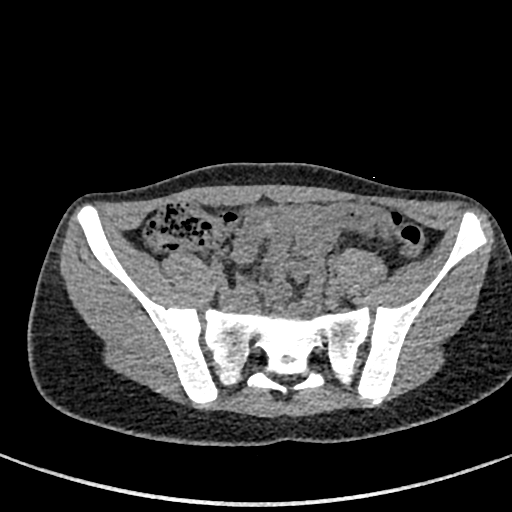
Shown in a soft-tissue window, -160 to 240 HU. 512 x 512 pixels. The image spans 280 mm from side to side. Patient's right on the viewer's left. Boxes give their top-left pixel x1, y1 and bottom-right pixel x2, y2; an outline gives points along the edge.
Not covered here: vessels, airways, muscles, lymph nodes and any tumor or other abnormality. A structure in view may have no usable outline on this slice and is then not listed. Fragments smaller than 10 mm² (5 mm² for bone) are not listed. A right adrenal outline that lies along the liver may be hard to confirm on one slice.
CT, axial slice, 13-year-old female.
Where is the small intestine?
Outline [267, 201, 281, 204, 370, 201, 383, 207, 380, 217, 391, 241, 385, 242, 364, 233, 343, 232, 327, 259, 320, 311, 294, 312, 242, 306, 219, 290, 210, 261, 236, 236, 243, 224, 243, 210].
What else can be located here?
- Large intestine: outline [178, 200, 195, 202, 209, 213, 235, 209, 241, 214, 240, 223, 235, 232, 214, 253, 194, 251, 156, 253, 149, 250, 142, 239, 141, 231, 144, 223, 161, 204]; outline [390, 207, 395, 208, 401, 212, 409, 221, 417, 224, 422, 229, 424, 241, 421, 249, 417, 254, 413, 256, 405, 256, 400, 253, 396, 241, 384, 224, 384, 213]
- Bones: outline [86, 206, 97, 212, 105, 238, 116, 259, 148, 299, 166, 310, 195, 310, 200, 325, 198, 345, 217, 391, 211, 401, 199, 403, 190, 398, 181, 383, 164, 339, 142, 303, 94, 255, 77, 218]; outline [364, 307, 368, 309, 369, 316, 367, 332, 357, 346, 352, 372, 346, 382, 333, 368, 326, 344, 314, 345, 306, 357, 305, 369, 293, 373, 268, 369, 269, 356, 261, 346, 254, 344, 240, 364, 241, 376, 225, 383, 217, 371, 214, 351, 206, 342, 205, 316, 209, 309, 271, 319, 310, 321]; outline [257, 373, 262, 373, 271, 381, 284, 387, 285, 391, 275, 388, 258, 387, 253, 384, 249, 385, 247, 382, 249, 378]; x1=295 y1=373 x2=323 y2=389; outline [467, 212, 479, 220, 486, 240, 450, 267, 429, 294, 405, 334, 389, 391, 378, 403, 373, 403, 371, 398, 362, 397, 358, 387, 371, 349, 377, 309, 398, 308, 408, 304, 437, 277, 450, 256, 462, 219]
- Skin surface: outline [232, 162, 314, 164, 402, 188, 456, 192, 479, 202, 490, 212, 510, 242, 510, 382, 470, 407, 437, 421, 379, 437, 331, 444, 279, 443, 245, 448, 179, 445, 89, 425, 54, 408, 43, 398, 32, 379, 27, 356, 27, 326, 44, 257, 66, 210, 88, 194, 136, 188, 197, 168]